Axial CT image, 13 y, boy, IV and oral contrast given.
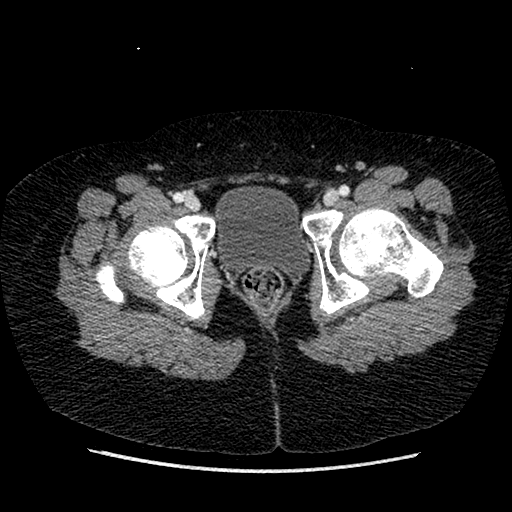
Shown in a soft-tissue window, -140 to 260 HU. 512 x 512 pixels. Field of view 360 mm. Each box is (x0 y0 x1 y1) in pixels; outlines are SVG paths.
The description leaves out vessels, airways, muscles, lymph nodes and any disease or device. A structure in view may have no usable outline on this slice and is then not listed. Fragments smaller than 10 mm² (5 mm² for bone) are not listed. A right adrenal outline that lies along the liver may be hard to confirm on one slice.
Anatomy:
Right femoral head at outline M105 264H109L113 267V281L123 297V300L120 302L111 299L105 293L96 279V274L98 270Z; outline M156 226L171 229L182 240L186 252V264L180 275L173 281L159 286L152 285L143 279L132 268L128 258V251L134 238L144 229Z; 16.3 cm². The urinary bladder is at outline M242 186L273 188L293 201L309 258V267L305 272L293 274L274 265H257L238 272L223 263L219 252L216 206L225 193Z; 32.9 cm². Rectum: (242 267 283 315); 7.5 cm². Left femoral head: outline M372 209L385 210L396 216L406 231L441 262L439 276L428 293L413 295L408 289V280L393 270H385L374 276H362L346 266L340 252L342 233L353 217Z; 26.3 cm². The other bones are at outline M196 215L211 218L214 221L215 228L213 235L205 243L207 251L201 273V299L204 311L196 318H192L179 308L166 303L156 295V292L161 286L168 284L170 286L192 273L195 265L192 242L185 233L175 226L174 222L185 216Z; outline M328 210H335L342 214L340 222L330 235V263L338 275L344 272L368 288L363 297L331 313L320 307L322 297L321 272L314 251L315 242L302 225L305 216Z. The skin surface is at outline M242 110L319 112L355 120L384 132L447 138L479 150L492 162L510 217V294L497 338L479 379L460 408L446 420L415 433L350 451L323 454L276 451L253 457H227L160 449L97 431L60 414L41 394L20 354L1 294V217L12 189L32 171L67 152L95 144L143 140L181 120Z.